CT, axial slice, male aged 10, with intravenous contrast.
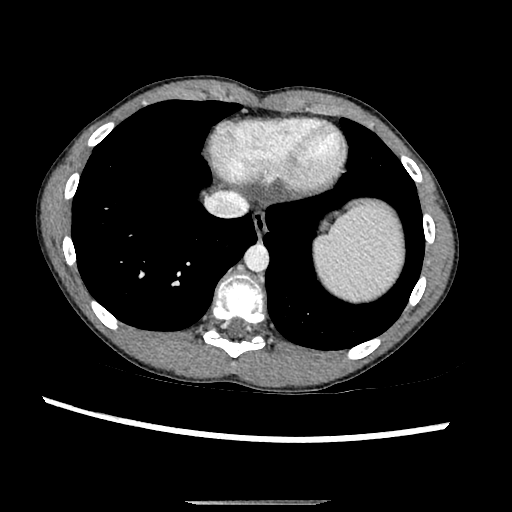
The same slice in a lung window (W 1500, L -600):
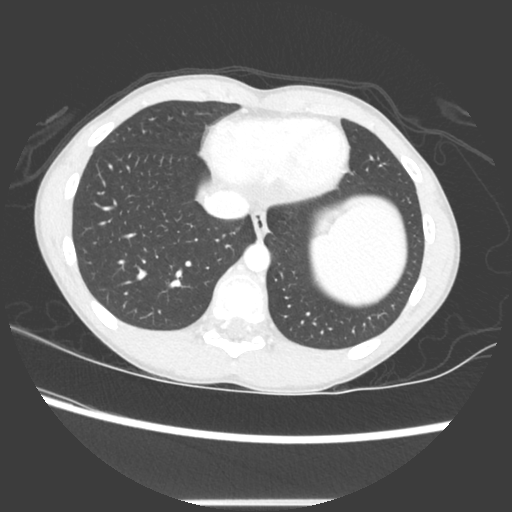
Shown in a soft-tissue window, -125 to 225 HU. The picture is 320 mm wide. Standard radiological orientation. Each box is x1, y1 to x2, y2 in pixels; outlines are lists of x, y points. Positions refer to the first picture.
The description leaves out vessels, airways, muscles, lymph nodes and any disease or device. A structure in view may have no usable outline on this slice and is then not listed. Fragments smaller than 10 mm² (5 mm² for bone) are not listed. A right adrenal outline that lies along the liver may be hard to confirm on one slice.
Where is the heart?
Outline [241, 109, 313, 114, 334, 120, 346, 140, 348, 155, 343, 173, 333, 187, 301, 199, 258, 204, 238, 189, 221, 182, 205, 162, 202, 146, 214, 124].
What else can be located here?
Vertebral canal: x1=226 y1=318 x2=246 y2=339
Right lung: outline [167, 100, 214, 100, 238, 106, 237, 110, 207, 128, 199, 155, 210, 178, 199, 187, 195, 198, 216, 218, 233, 220, 249, 215, 256, 239, 217, 280, 207, 308, 196, 321, 180, 329, 162, 330, 145, 329, 122, 321, 88, 290, 78, 268, 72, 240, 72, 203, 92, 151, 127, 118, 147, 106]
Left lung: outline [343, 118, 372, 132, 413, 181, 421, 211, 423, 258, 419, 276, 405, 306, 384, 331, 350, 347, 318, 349, 285, 337, 270, 316, 266, 290, 270, 252, 264, 244, 264, 237, 270, 230, 266, 224, 266, 212, 271, 206, 319, 197, 336, 187, 348, 171, 350, 146, 340, 123] with a hole [355, 195, 376, 195, 389, 201, 398, 210, 406, 233, 406, 265, 400, 279, 383, 298, 361, 306, 350, 306, 328, 296, 317, 285, 309, 259, 309, 240, 317, 216]
Esophagus: x1=251 y1=210 x2=267 y2=238
Spleen: outline [367, 200, 384, 203, 397, 215, 404, 257, 399, 274, 383, 293, 370, 300, 351, 301, 329, 290, 320, 280, 313, 243, 319, 235, 327, 235, 341, 215]
Bone: x1=62 y1=237 x2=75 y2=264; x1=64 y1=173 x2=78 y2=198; outline [110, 122, 113, 124, 110, 131, 96, 144, 89, 145, 88, 140, 90, 136, 99, 127]; outline [93, 301, 99, 304, 115, 318, 117, 326, 114, 329, 106, 326, 98, 318, 91, 306, 91, 303]; outline [211, 330, 217, 333, 218, 336, 221, 338, 231, 342, 238, 343, 241, 343, 243, 341, 250, 342, 255, 337, 258, 336, 263, 340, 264, 345, 259, 349, 247, 350, 236, 357, 232, 357, 222, 348, 209, 344, 204, 340, 203, 337, 206, 332]; x1=214 y1=275 x2=263 y2=322; outline [374, 339, 378, 339, 380, 342, 373, 351, 361, 358, 352, 359, 349, 357, 348, 354, 352, 348, 359, 344]; outline [402, 156, 411, 159, 419, 168, 421, 173, 420, 181, 416, 181, 407, 171, 402, 163]; outline [422, 277, 425, 279, 426, 282, 424, 291, 419, 300, 414, 305, 412, 305, 410, 303, 410, 296, 417, 282]; x1=423 y1=214 x2=435 y2=243
Body surface (skin): outline [197, 75, 229, 78, 261, 90, 309, 86, 351, 96, 379, 113, 435, 177, 453, 216, 458, 237, 458, 261, 451, 285, 437, 308, 407, 340, 352, 379, 311, 393, 283, 394, 230, 383, 190, 383, 154, 375, 129, 362, 101, 339, 73, 308, 54, 278, 36, 230, 38, 193, 54, 161, 89, 123, 133, 92, 160, 80]